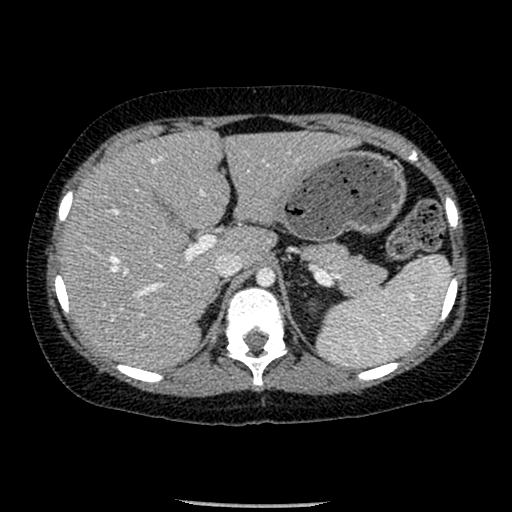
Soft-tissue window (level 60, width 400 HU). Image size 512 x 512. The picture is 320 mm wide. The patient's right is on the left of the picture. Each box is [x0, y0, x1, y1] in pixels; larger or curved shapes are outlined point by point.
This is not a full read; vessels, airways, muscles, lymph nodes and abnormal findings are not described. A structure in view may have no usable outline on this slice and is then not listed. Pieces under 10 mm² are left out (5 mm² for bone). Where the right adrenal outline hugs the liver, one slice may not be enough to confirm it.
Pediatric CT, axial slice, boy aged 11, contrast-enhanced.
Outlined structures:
The liver is at outline 197,130 206,130 217,136 320,132 352,137 359,143 318,159 286,185 272,220 277,238 271,248 256,255 241,255 228,250 217,255 214,261 217,282 197,318 199,341 187,359 157,370 112,361 89,342 70,308 60,263 60,240 66,218 80,187 102,162 136,144. The right adrenal gland is at [212, 280, 225, 301]. The spinal canal is at [245, 332, 266, 349]. The stomach is at outline 351,151 383,155 394,161 403,173 405,198 393,219 375,233 348,227 334,237 319,240 306,239 287,230 278,219 287,189 319,161. The pancreas is at outline 327,242 338,242 359,256 385,268 388,271 387,278 376,287 356,295 345,295 340,291 335,279 328,271 319,265 302,260 298,254 298,250 305,246. Spleen at outline 431,254 442,255 447,261 447,287 431,325 412,347 392,360 361,368 336,365 318,354 316,341 329,309 385,287 409,263. Large intestine: outline 427,197 437,200 441,205 442,214 447,225 442,244 432,253 420,250 403,260 392,259 385,251 388,237 414,205. Skeleton: [55, 276, 68, 310]; [59, 192, 72, 219]; outline 121,365 153,372 158,374 161,378 157,381 151,382 136,379 123,373 118,368; outline 251,288 267,292 275,299 285,350 282,355 274,358 265,366 261,372 262,382 260,385 254,383 254,375 246,364 231,357 226,332 229,325 230,302 237,293 with a hole 254,326 269,335 264,346 267,353 258,358 248,357 245,354 248,348 242,339 243,335; outline 389,363 396,364 395,368 381,377 377,377 374,379 362,379 359,377 359,375 362,372; outline 452,280 455,280 457,285 455,298 447,314 443,318 441,318 443,301 447,289; [445, 199, 457, 226]. Outer skin contour at outline 276,84 331,86 383,96 416,114 443,144 475,197 489,245 489,317 483,345 471,372 452,392 432,401 363,417 310,423 242,426 182,423 109,409 78,397 60,381 48,364 34,333 26,295 26,253 30,229 42,194 59,163 90,123 126,100 180,88.